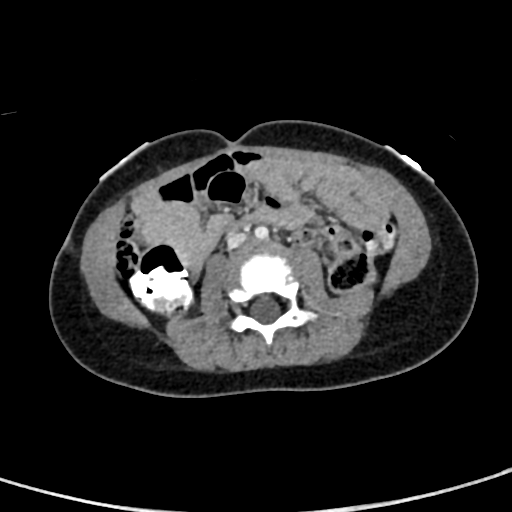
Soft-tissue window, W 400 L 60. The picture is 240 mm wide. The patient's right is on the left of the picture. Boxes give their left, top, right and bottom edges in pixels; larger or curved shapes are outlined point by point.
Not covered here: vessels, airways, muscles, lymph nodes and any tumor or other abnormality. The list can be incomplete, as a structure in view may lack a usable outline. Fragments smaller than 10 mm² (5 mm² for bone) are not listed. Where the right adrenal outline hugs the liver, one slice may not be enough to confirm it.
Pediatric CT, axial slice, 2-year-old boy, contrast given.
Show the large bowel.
Outline (127, 208) (136, 218) (138, 227) (135, 241) (142, 252) (155, 243) (166, 243) (177, 251) (183, 261) (193, 287) (194, 300) (189, 311) (179, 319) (165, 317) (141, 305) (134, 299) (128, 286) (116, 275) (114, 241) (120, 218); outline (386, 221) (394, 225) (396, 239) (388, 252) (373, 259) (377, 271) (376, 279) (349, 293) (336, 294) (330, 291) (327, 285) (327, 275) (334, 261) (334, 252) (324, 234) (324, 228) (329, 224) (338, 223) (377, 231).
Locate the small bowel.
Outline (229, 150) (249, 150) (276, 157) (350, 166) (371, 182) (389, 208) (390, 216) (379, 229) (353, 226) (342, 221) (311, 194) (304, 193) (304, 200) (325, 220) (322, 234) (314, 243) (294, 246) (289, 233) (280, 226) (248, 223) (239, 230) (228, 228) (205, 259) (195, 283) (180, 252) (172, 244) (154, 241) (142, 249) (137, 241) (140, 224) (130, 200).
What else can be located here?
Bone: outline (261, 255) (276, 256) (284, 261) (289, 269) (290, 277) (297, 284) (295, 305) (301, 311) (312, 315) (298, 325) (278, 328) (270, 341) (267, 341) (255, 329) (246, 328) (238, 331) (232, 325) (240, 316) (252, 318) (262, 325) (269, 325) (292, 306) (293, 303) (289, 298) (274, 291) (256, 293) (244, 301) (236, 301) (231, 297) (233, 291) (242, 287) (241, 271) (243, 266) (253, 257)
Body surface (skin): outline (274, 120) (319, 122) (378, 142) (410, 166) (423, 181) (439, 187) (459, 215) (477, 262) (477, 293) (459, 334) (434, 357) (412, 369) (368, 383) (323, 391) (267, 390) (219, 397) (166, 397) (113, 383) (83, 367) (68, 352) (56, 332) (50, 315) (48, 290) (58, 251) (90, 191) (97, 183) (113, 177) (120, 168) (163, 136) (184, 130) (209, 130) (228, 140) (236, 140) (255, 126)